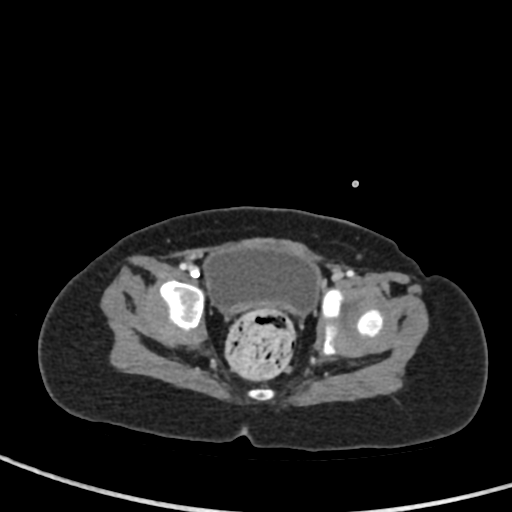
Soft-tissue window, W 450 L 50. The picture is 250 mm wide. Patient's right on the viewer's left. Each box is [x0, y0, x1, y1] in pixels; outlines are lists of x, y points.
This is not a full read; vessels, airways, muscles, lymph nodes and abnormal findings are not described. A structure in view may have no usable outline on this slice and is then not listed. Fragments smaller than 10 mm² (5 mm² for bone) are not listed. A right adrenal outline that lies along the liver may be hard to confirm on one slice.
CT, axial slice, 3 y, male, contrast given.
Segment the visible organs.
Urinary bladder at outline 244,245 281,246 314,264 320,272 321,281 313,308 302,316 271,306 235,313 220,311 208,291 204,261 217,250. Rectum at outline 261,308 277,310 290,320 295,332 295,346 288,363 278,374 269,379 251,380 242,377 232,368 226,358 225,343 228,332 237,319. Left femoral head at [358, 309, 383, 336]. Other bones: [160, 280, 203, 329]; [250, 390, 272, 400]; [323, 290, 341, 317]; [324, 327, 333, 353]. The skin surface is at outline 237,206 289,208 353,222 386,237 424,270 459,287 477,312 487,346 485,390 472,418 450,435 416,445 305,452 264,448 245,441 204,443 169,439 87,421 60,407 42,380 38,340 44,318 64,286 96,257 141,228 191,212.